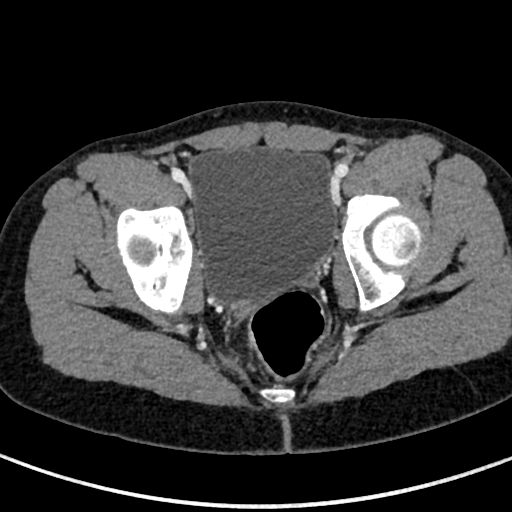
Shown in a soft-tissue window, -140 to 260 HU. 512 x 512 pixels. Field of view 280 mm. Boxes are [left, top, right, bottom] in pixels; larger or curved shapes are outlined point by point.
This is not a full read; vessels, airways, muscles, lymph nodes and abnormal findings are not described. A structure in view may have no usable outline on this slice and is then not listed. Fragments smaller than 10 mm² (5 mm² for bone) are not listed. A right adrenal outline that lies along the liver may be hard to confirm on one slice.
Pediatric CT, axial slice, boy aged 13, contrast given.
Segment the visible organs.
Urinary bladder at outline 256,146 321,153 328,158 330,192 337,216 335,236 323,262 299,283 253,303 225,307 212,298 206,285 188,164 201,152. The rectum is at outline 300,287 310,288 320,296 329,314 330,329 326,339 312,353 307,370 294,381 279,383 268,374 254,351 247,331 248,318 263,302. Left femoral head at [372, 214, 420, 267]. Other bones at outline 168,206 181,213 191,243 191,264 185,288 179,306 173,311 154,309 140,298 118,246 118,219 125,210 145,211; [261, 390, 293, 403]; outline 367,194 389,196 398,202 396,206 376,216 364,228 363,243 372,261 383,272 399,275 403,286 388,301 370,309 363,309 360,306 356,282 344,252 342,235 348,218 348,203 356,196. The outer skin contour is at outline 258,100 286,100 362,117 423,122 472,144 510,170 510,403 456,425 386,445 325,455 256,459 176,453 84,433 43,419 1,394 0,229 1,220 22,193 55,164 97,140 146,130 219,106.